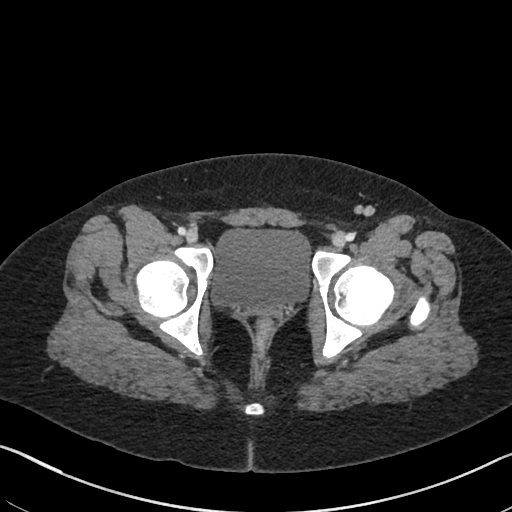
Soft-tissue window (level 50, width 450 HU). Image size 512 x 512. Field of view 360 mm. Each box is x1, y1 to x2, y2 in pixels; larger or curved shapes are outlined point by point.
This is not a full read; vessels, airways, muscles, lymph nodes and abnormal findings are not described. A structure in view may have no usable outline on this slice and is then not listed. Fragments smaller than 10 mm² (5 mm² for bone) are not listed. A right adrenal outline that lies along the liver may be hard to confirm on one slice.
Axial CT, 9 y, girl, with contrast.
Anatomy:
[{"structure": "right femoral head", "location": ["x1=136 y1=261 x2=189 y2=316"], "area": "about 12.1 cm² on this slice"},
{"structure": "urinary bladder", "location": ["outline [233, 228, 289, 230, 306, 237, 310, 256, 309, 286, 304, 301, 285, 301, 264, 307, 243, 304, 219, 306, 212, 302, 210, 289, 219, 261, 216, 245, 224, 232]"], "area": "about 34.9 cm² on this slice"},
{"structure": "rectum", "location": ["x1=256 y1=316 x2=273 y2=361"], "area": "about 2.8 cm² on this slice"},
{"structure": "left femoral head", "location": ["outline [359, 265, 376, 268, 389, 279, 394, 288, 393, 300, 380, 320, 365, 326, 355, 325, 343, 319, 337, 313, 333, 290, 336, 281, 345, 271]", "x1=410 y1=296 x2=430 y2=326"], "area": "about 16.3 cm² on this slice"},
{"structure": "other bones", "location": ["outline [186, 247, 207, 248, 212, 256, 212, 267, 206, 278, 207, 284, 201, 298, 197, 319, 197, 336, 201, 348, 200, 354, 190, 350, 177, 338, 165, 332, 160, 327, 163, 322, 187, 311, 197, 297, 198, 277, 195, 268, 186, 264, 174, 253, 177, 249]", "x1=246 y1=404 x2=262 y2=413", "outline [318, 251, 343, 254, 349, 257, 350, 260, 329, 280, 327, 303, 333, 316, 357, 328, 361, 332, 361, 335, 331, 357, 327, 357, 323, 354, 323, 347, 326, 339, 326, 314, 319, 289, 320, 284, 312, 269, 312, 260]"]},
{"structure": "outer skin contour", "location": ["outline [259, 153, 326, 158, 390, 178, 414, 190, 441, 210, 484, 227, 510, 246, 510, 407, 434, 445, 366, 465, 293, 475, 236, 475, 201, 471, 173, 461, 148, 461, 126, 455, 102, 443, 83, 439, 0, 400, 1, 260, 39, 229, 122, 182, 197, 160]"]}]